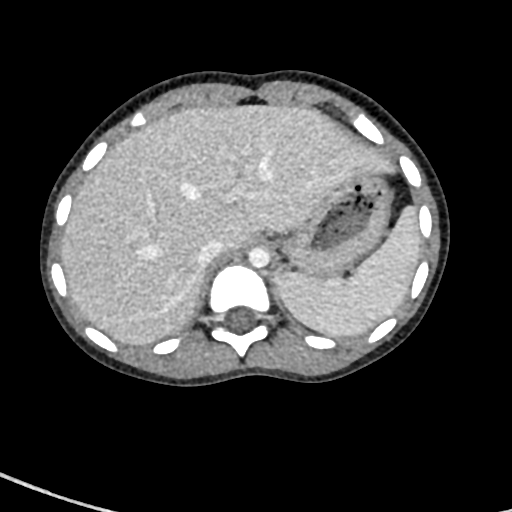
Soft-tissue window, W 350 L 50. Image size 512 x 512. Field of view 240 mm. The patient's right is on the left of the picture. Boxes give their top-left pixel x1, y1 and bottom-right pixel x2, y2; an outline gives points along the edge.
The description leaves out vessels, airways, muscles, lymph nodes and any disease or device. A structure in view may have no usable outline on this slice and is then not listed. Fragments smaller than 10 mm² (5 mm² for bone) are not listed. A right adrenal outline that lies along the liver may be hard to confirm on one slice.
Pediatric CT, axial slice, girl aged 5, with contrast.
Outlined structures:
Vertebral canal: x1=224 y1=306 x2=257 y2=333
Liver: outline [210, 105, 277, 105, 311, 110, 386, 153, 396, 170, 350, 176, 326, 193, 296, 229, 286, 232, 266, 230, 253, 243, 230, 249, 214, 258, 205, 269, 195, 312, 179, 333, 149, 345, 118, 341, 81, 314, 68, 290, 62, 251, 70, 213, 91, 172, 121, 140, 160, 118]
Spleen: outline [409, 205, 415, 207, 417, 214, 417, 261, 407, 293, 387, 318, 357, 335, 332, 336, 309, 327, 289, 312, 272, 283, 275, 274, 300, 273, 334, 286, 341, 284, 378, 250]
Stomach: outline [365, 175, 380, 176, 391, 192, 387, 231, 376, 248, 345, 273, 334, 277, 314, 275, 289, 261, 282, 251, 282, 242, 299, 231, 334, 190]
Bone: x1=51 y1=264 x2=66 y2=295; x1=56 y1=195 x2=71 y2=224; x1=83 y1=142 x2=106 y2=170; x1=86 y1=328 x2=116 y2=351; x1=132 y1=113 x2=145 y2=125; x1=154 y1=339 x2=178 y2=353; x1=211 y1=266 x2=268 y2=311; outline [259, 326, 265, 327, 267, 332, 266, 335, 261, 339, 253, 341, 247, 347, 243, 355, 240, 355, 228, 342, 218, 340, 212, 335, 212, 332, 214, 330, 220, 328, 224, 331, 242, 336]; x1=305 y1=336 x2=334 y2=348; x1=354 y1=114 x2=383 y2=143; x1=369 y1=319 x2=395 y2=342; x1=400 y1=156 x2=420 y2=186; x1=411 y1=262 x2=428 y2=297; x1=419 y1=206 x2=431 y2=236
Body surface (skin): outline [278, 70, 321, 74, 367, 95, 401, 124, 429, 161, 447, 205, 449, 245, 441, 279, 423, 317, 391, 351, 356, 371, 328, 381, 301, 382, 249, 376, 207, 385, 168, 385, 126, 375, 95, 360, 69, 337, 57, 320, 41, 278, 42, 221, 48, 198, 62, 170, 98, 124, 132, 96, 154, 84, 192, 72, 261, 73]